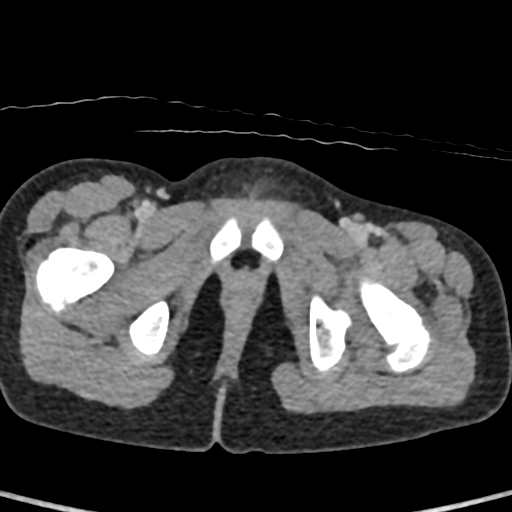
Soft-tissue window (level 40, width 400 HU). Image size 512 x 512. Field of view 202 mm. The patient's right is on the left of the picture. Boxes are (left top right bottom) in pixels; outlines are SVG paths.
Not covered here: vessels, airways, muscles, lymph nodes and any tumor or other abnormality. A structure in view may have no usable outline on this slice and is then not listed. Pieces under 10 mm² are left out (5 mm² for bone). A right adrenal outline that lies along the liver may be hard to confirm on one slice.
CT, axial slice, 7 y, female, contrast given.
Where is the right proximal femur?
Outline M61 248L102 254L111 262L113 271L95 290L84 293L75 301L65 300L63 308L57 311L43 299L36 278L40 264L53 251Z.
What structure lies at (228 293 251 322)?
Rectum.
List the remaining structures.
Left proximal femur: outline M365 281L378 284L394 294L418 315L427 331L428 344L425 353L422 359L410 369L398 371L389 363L387 356L397 348L399 343H389L373 323L360 293V286Z
Other bones: (130 302 167 354); (210 220 239 259); (252 221 282 259); (310 298 349 370)
Skin surface: outline M232 156H273L288 160L359 196L427 214L468 234L487 253L510 294V299H506L511 328L510 401L486 419L458 429L391 445L309 455H252L132 447L41 427L2 404L1 201L34 174L76 158L133 162L175 181L199 166Z